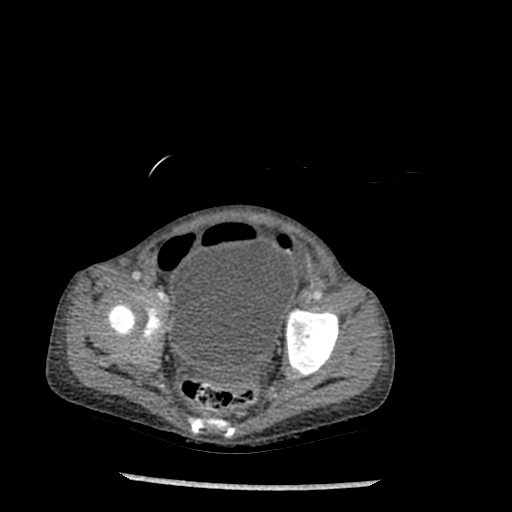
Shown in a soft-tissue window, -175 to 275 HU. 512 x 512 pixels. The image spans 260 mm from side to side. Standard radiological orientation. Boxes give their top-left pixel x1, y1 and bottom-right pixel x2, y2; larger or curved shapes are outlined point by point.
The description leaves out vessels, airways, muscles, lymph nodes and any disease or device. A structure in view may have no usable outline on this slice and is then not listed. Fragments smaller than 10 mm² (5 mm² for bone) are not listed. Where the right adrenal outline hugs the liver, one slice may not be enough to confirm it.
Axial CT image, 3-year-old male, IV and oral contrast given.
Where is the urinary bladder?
Outline [252, 240, 269, 242, 288, 256, 297, 278, 294, 296, 271, 351, 260, 368, 234, 381, 200, 378, 178, 363, 168, 342, 173, 308, 171, 275, 185, 258, 198, 249].
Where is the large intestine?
Outline [224, 221, 245, 221, 281, 230, 288, 235, 293, 247, 288, 251, 279, 244, 264, 238, 208, 244, 193, 249, 167, 271, 158, 266, 156, 254, 159, 246, 167, 238].
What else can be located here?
Rectum: outline [184, 373, 214, 383, 230, 383, 243, 378, 255, 378, 261, 385, 261, 395, 249, 411, 240, 415, 218, 417, 192, 413, 182, 405, 176, 395, 178, 377]
Right femoral head: x1=109 y1=303 x2=134 y2=333
Other bones: x1=145 y1=309 x2=157 y2=335; x1=191 y1=419 x2=202 y2=432; x1=214 y1=420 x2=224 y2=426; x1=226 y1=428 x2=233 y2=435; outline [298, 311, 318, 314, 327, 312, 333, 314, 337, 319, 337, 337, 329, 356, 315, 371, 307, 374, 303, 374, 293, 367, 288, 355, 286, 335, 288, 320, 291, 314]
Outer skin contour: outline [228, 205, 268, 208, 303, 225, 318, 236, 342, 266, 375, 295, 389, 321, 395, 353, 391, 386, 382, 403, 361, 417, 290, 441, 220, 448, 185, 441, 81, 407, 59, 396, 48, 381, 46, 357, 56, 308, 71, 279, 84, 268, 129, 249, 188, 214]